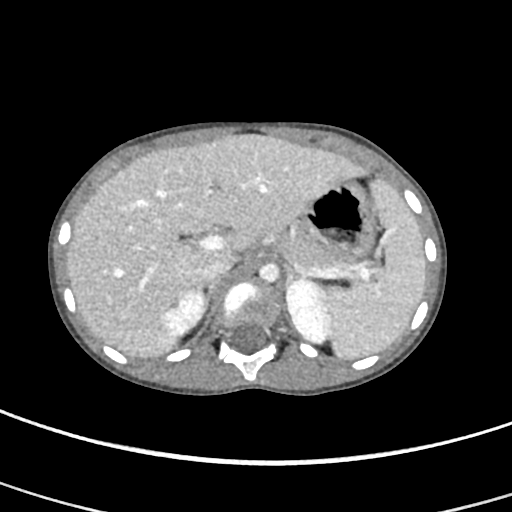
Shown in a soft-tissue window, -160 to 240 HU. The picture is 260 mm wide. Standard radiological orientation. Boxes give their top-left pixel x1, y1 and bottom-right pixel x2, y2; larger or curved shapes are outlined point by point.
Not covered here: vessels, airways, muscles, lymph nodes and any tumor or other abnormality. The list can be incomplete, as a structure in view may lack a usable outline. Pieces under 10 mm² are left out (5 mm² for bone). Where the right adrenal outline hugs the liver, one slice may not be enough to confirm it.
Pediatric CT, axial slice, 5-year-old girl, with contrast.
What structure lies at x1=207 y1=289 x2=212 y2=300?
Right adrenal gland.
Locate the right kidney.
At x1=160 y1=289 x2=206 y2=338.
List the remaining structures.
- Spinal canal: x1=233 y1=325 x2=265 y2=353
- Liver: outline [242, 135, 276, 138, 336, 154, 359, 164, 367, 174, 331, 182, 282, 226, 237, 257, 207, 264, 200, 271, 202, 285, 183, 290, 176, 303, 159, 315, 159, 326, 175, 344, 170, 351, 141, 357, 99, 339, 82, 317, 68, 271, 70, 238, 82, 206, 110, 176, 138, 157]
- Spleen: outline [374, 179, 393, 187, 415, 219, 424, 254, 423, 286, 411, 317, 390, 344, 369, 355, 343, 359, 336, 355, 331, 344, 334, 320, 328, 289, 331, 286, 355, 289, 378, 281, 384, 272, 386, 242, 396, 232, 394, 227, 387, 229, 380, 221, 369, 185]
- Stomach: outline [343, 180, 353, 180, 362, 187, 370, 202, 375, 226, 371, 251, 365, 257, 351, 262, 338, 261, 323, 248, 303, 238, 296, 226, 300, 213, 321, 192, 335, 182]
- Pancreas: x1=278 y1=238 x2=334 y2=268
- Left adrenal gland: x1=285 y1=276 x2=290 y2=286
- Left kidney: x1=286 y1=279 x2=331 y2=343
- Bones: x1=59 y1=223 x2=69 y2=243; x1=64 y1=290 x2=74 y2=310; x1=104 y1=347 x2=125 y2=362; x1=169 y1=350 x2=189 y2=361; outline [224, 344, 232, 350, 247, 356, 254, 354, 271, 345, 274, 347, 275, 351, 273, 356, 260, 366, 255, 376, 252, 379, 248, 379, 244, 376, 238, 367, 233, 363, 225, 361, 220, 356, 220, 351, 222, 345]; outline [244, 283, 251, 285, 254, 288, 255, 292, 245, 299, 235, 310, 228, 312, 226, 310, 225, 302, 229, 292, 235, 286]; x1=301 y1=344 x2=316 y2=356; x1=354 y1=356 x2=376 y2=369; x1=405 y1=191 x2=421 y2=212; x1=412 y1=303 x2=427 y2=327; x1=426 y1=240 x2=435 y2=260
- Skin surface: outline [211, 121, 294, 121, 344, 128, 380, 147, 423, 189, 443, 232, 445, 285, 433, 323, 419, 344, 400, 363, 360, 385, 315, 395, 291, 395, 259, 389, 217, 395, 183, 395, 150, 389, 119, 377, 95, 361, 73, 338, 54, 302, 48, 272, 50, 230, 67, 194, 98, 159, 116, 146, 164, 128]